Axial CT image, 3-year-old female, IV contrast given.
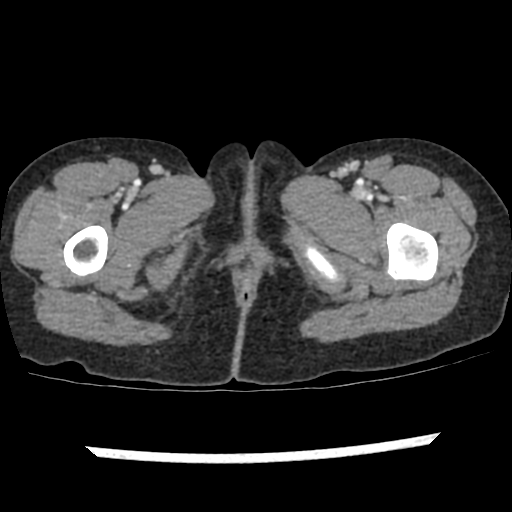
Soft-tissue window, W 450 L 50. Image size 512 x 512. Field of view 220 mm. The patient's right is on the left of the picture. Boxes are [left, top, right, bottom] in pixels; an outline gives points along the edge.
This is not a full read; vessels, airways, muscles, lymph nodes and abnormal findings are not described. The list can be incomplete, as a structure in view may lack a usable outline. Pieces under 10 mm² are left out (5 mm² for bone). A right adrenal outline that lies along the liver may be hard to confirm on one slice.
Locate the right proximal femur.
At [64, 226, 107, 275].
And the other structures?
- Left proximal femur: [387, 223, 437, 279]
- Other bones: [306, 247, 336, 279]
- Skin surface: outline 99,137 156,140 173,146 195,162 203,162 222,148 236,144 276,143 304,158 315,158 349,144 381,138 414,138 443,146 471,164 510,211 510,303 491,333 465,347 399,369 337,374 300,383 178,387 110,380 71,365 37,363 18,346 1,303 4,299 0,271 4,213 1,208 16,178 36,158 59,145